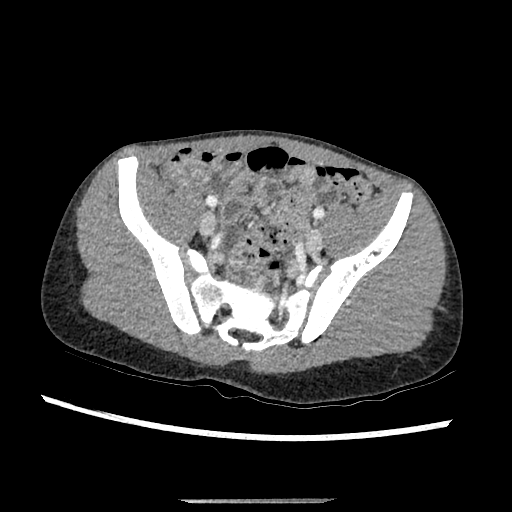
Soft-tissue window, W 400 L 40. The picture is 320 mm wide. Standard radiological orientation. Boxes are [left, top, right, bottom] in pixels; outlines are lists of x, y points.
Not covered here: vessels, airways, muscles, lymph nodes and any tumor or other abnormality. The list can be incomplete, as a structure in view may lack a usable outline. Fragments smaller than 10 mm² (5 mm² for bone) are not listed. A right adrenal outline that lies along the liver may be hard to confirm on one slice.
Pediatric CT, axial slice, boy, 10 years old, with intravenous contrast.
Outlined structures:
[{"structure": "small intestine", "location": ["outline 267,144 278,145 310,162 314,178 308,182 296,181 257,214 236,238 228,254 223,253 220,251 217,197 192,188 169,188 160,176 160,166 171,152 183,146 238,151"], "area": "31.8 cm²"},
{"structure": "large intestine", "location": ["outline 316,164 358,169 373,184 373,193 360,203 341,202 333,208 317,206 312,210 309,229 293,245 278,290 261,291 233,281 228,275 228,264 242,233 255,220 272,211 297,182 312,182 316,177"], "area": "29.2 cm²"},
{"structure": "bones", "location": ["outline 131,156 134,156 138,163 135,178 136,194 145,219 159,236 178,248 184,269 184,283 200,328 196,333 185,332 172,319 150,255 128,229 120,215 118,160", "outline 189,249 203,257 208,273 216,281 226,281 269,298 273,306 266,320 274,331 281,331 290,315 288,308 280,304 282,298 287,300 301,290 309,292 305,315 297,334 285,343 270,345 261,350 247,350 243,346 244,343 257,343 264,338 256,331 231,327 227,334 235,339 237,344 222,339 216,328 233,317 232,308 225,301 219,304 208,323 201,318 191,287 203,273 192,266 187,253", "outline 403,192 412,194 411,206 406,224 394,248 356,282 328,326 318,336 307,343 304,342 302,332 308,321 316,292 331,273 330,267 339,259 360,252 379,235 389,221", "[305, 265, 321, 287]"]},
{"structure": "skin surface", "location": ["outline 226,130 265,130 321,140 399,172 425,191 453,244 463,295 459,342 441,370 423,381 380,395 327,403 285,403 218,382 179,381 140,373 72,349 54,335 42,312 42,279 58,226 72,196 85,178 106,157 129,144"]}]